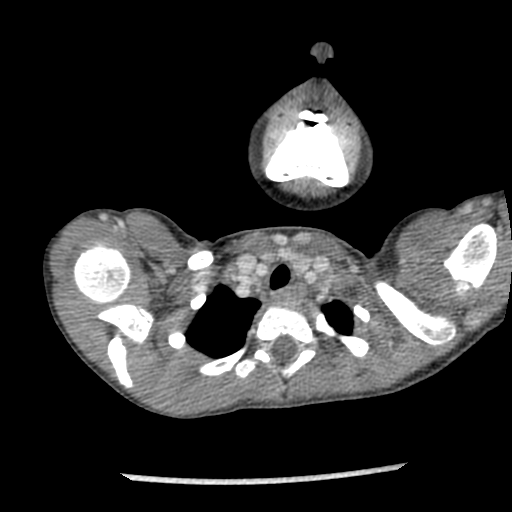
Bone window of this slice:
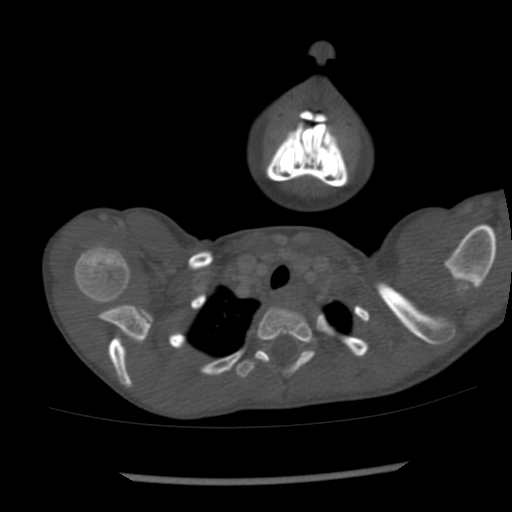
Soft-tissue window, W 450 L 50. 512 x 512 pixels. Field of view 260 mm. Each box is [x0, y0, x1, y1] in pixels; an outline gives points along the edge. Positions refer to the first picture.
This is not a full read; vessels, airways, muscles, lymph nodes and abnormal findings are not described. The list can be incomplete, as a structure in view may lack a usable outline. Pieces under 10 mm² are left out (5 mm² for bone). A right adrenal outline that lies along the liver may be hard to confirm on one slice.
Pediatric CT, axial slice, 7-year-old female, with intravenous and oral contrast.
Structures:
[{"structure": "vertebral canal", "location": ["[273, 338, 297, 362]"]},
{"structure": "right lung", "location": ["outline 218,284 226,285 238,296 257,299 260,306 247,332 244,344 229,355 211,358 193,349 187,343 184,333 193,315 204,304 210,291"], "area": "area 9.5 cm²"},
{"structure": "left lung", "location": ["[323, 302, 351, 333]"], "area": "area 1.7 cm²"},
{"structure": "esophagus", "location": ["[275, 284, 298, 299]"]},
{"structure": "bone", "location": ["[74, 245, 129, 302]", "outline 123,304 130,304 139,307 147,312 152,318 147,335 140,343 134,341 126,335 115,324 98,317 98,315 104,310", "outline 116,336 118,336 121,339 122,344 126,350 126,369 132,381 132,385 130,387 127,387 120,382 107,353 108,344", "[168, 332, 184, 348]", "[188, 251, 213, 269]", "[190, 291, 205, 309]", "outline 240,350 243,350 242,354 229,370 217,375 208,375 200,371 200,369 205,364 230,356", "[235, 360, 255, 377]", "[254, 348, 270, 362]", "[256, 307, 314, 343]", "outline 304,110 325,115 327,117 325,123 347,140 348,143 342,150 348,168 348,181 344,185 329,186 307,176 275,181 266,175 265,168 282,131 294,129 299,122 306,127 313,127 318,123 299,118 297,115", "[283, 349, 315, 375]", "[316, 314, 334, 335]", "[341, 336, 368, 357]", "[354, 305, 369, 322]", "outline 379,282 383,282 399,292 425,314 444,318 454,328 454,335 450,339 435,345 414,335 401,323 380,297 376,288 376,285", "[444, 224, 496, 293]"]},
{"structure": "body surface (skin)", "location": ["outline 480,194 496,194 510,209 510,301 496,326 461,356 419,383 385,395 298,407 249,409 198,419 159,415 123,397 78,356 57,326 46,296 43,260 48,243 70,220 95,209 153,210 201,238 306,222 356,248 370,251 410,214 427,208 452,206", "outline 315,76 326,79 349,105 371,143 372,164 363,185 348,199 322,211 299,214 277,203 258,185 248,162 248,144 257,121 286,92"]}]